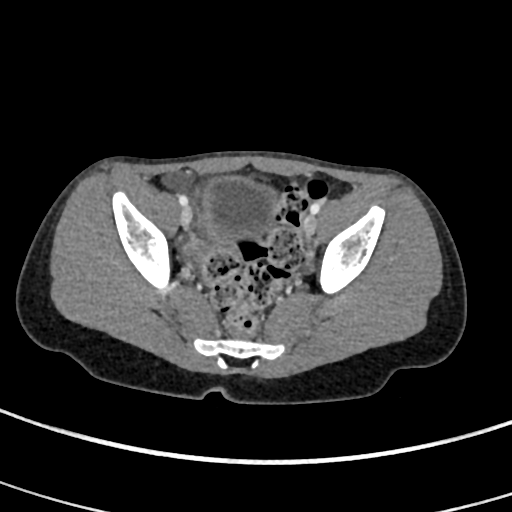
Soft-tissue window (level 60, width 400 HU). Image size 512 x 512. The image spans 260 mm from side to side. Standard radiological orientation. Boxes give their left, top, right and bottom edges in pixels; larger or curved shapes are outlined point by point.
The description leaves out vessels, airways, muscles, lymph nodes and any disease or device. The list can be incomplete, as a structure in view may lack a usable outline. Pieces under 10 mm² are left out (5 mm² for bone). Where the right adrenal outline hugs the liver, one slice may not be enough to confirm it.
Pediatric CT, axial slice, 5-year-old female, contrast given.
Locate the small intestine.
At left=250, top=170, right=274, bottom=185.
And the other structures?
Large intestine: outline (184, 168) (190, 168) (196, 173) (197, 179) (192, 188) (187, 191) (175, 191) (165, 187) (162, 184) (162, 176) (175, 170); outline (311, 179) (325, 182) (329, 192) (314, 201) (303, 218) (305, 259) (293, 279) (262, 310) (257, 310) (243, 298) (224, 313) (215, 310) (204, 291) (201, 276) (204, 254) (217, 245) (229, 245) (265, 233) (276, 217) (282, 187) (301, 186)
Urinary bladder: outline (221, 175) (243, 176) (274, 191) (275, 214) (264, 231) (228, 243) (218, 242) (212, 237) (206, 225) (203, 197) (208, 182)
Rectum: outline (240, 300) (244, 300) (247, 302) (253, 308) (257, 316) (257, 329) (255, 334) (248, 337) (242, 337) (235, 334) (228, 328) (225, 322) (226, 315)
Gonads (ovaries): left=183, top=250, right=192, bottom=260; left=299, top=264, right=310, bottom=274
Skeleton: outline (117, 192) (122, 192) (130, 203) (165, 238) (168, 250) (169, 277) (167, 285) (162, 289) (153, 285) (141, 274) (124, 249) (112, 205) (112, 199); outline (197, 339) (210, 341) (244, 341) (256, 344) (268, 344) (273, 346) (281, 345) (283, 346) (283, 351) (273, 359) (268, 359) (259, 354) (250, 355) (247, 357) (237, 357) (223, 352) (218, 352) (214, 355) (205, 355) (196, 349) (194, 342); outline (375, 205) (384, 211) (384, 218) (367, 263) (342, 288) (332, 293) (326, 292) (320, 282) (322, 261) (326, 248) (338, 234) (363, 217)
Outer skin contour: outline (230, 150) (287, 152) (340, 164) (386, 168) (412, 180) (441, 214) (463, 269) (466, 320) (454, 349) (433, 365) (401, 371) (366, 397) (300, 405) (247, 405) (220, 397) (171, 397) (108, 383) (29, 337) (16, 309) (18, 278) (44, 216) (74, 177) (93, 163) (114, 156) (167, 158)